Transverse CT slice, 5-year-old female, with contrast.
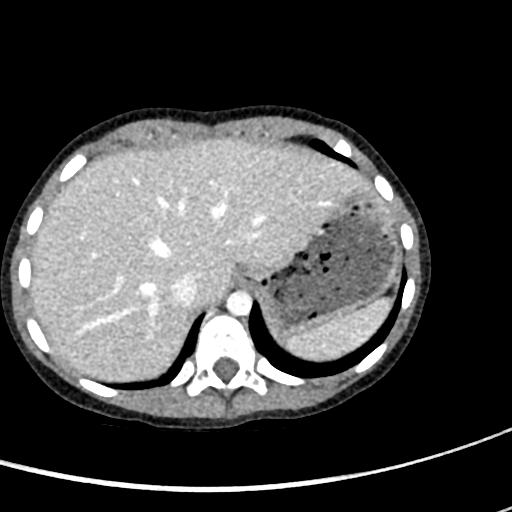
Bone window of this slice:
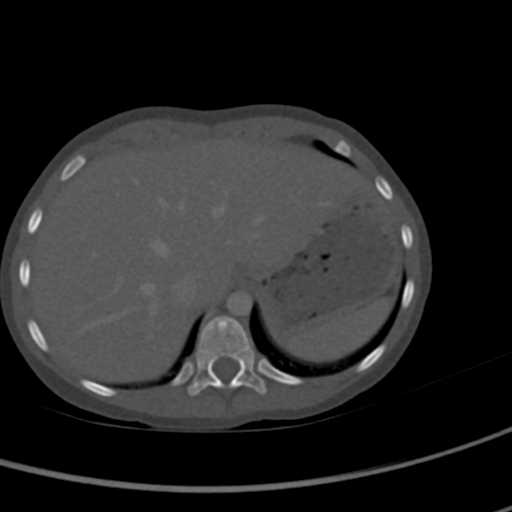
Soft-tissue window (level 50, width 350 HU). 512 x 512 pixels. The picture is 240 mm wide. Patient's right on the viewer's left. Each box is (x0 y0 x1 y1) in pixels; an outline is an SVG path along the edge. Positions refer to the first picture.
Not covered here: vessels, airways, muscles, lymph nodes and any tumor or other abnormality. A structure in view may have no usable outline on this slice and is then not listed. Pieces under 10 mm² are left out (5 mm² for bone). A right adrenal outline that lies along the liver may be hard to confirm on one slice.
Anatomy:
[{"structure": "liver", "location": ["outline M203 140L266 146L331 162L361 174L374 188L344 198L320 218L284 261L272 269L261 272L238 266L232 274L231 288L212 307L200 309L196 305V283L187 276H177L170 285L171 295L176 303L188 307L190 314L177 353L160 373L139 380L105 381L76 371L46 339L32 304V251L52 204L76 177L106 156L167 151Z"]},
{"structure": "right lung", "location": ["outline M196 323L197 326L193 348L191 352L180 361L178 368L176 370H173L174 365L179 360L182 351L188 341V337Z"]},
{"structure": "spinal canal", "location": ["(214 358 237 380)"]},
{"structure": "esophagus", "location": ["(235 269 252 288)"]},
{"structure": "left lung", "location": ["outline M254 308L257 309L263 329L271 343L289 358L308 366L335 364L345 359L365 346L379 332L392 313L394 316L385 336L358 361L334 373L303 376L294 375L279 369L258 350L250 330V315Z", "(314 141 335 156)"]},
{"structure": "stomach", "location": ["outline M374 191L389 207L397 237V268L391 284L357 307L291 333L276 334L260 302L259 277L286 262L318 224L343 201L355 194Z"]},
{"structure": "spleen", "location": ["outline M383 297L390 298L391 304L380 325L363 343L339 357L326 360L307 359L291 352L285 344V340L297 332Z"]},
{"structure": "skeleton", "location": ["(18 258 30 287)", "(27 207 42 234)", "(27 319 49 351)", "(60 154 85 181)", "(80 379 116 396)", "(172 361 193 386)", "outline M216 316H228L242 326L250 340L254 354L253 371L263 380L265 393L260 394L246 385L229 388L228 384L240 367L236 360L227 355L220 356L212 365V371L225 387L218 388L208 385L195 395L188 393V387L198 372L196 353L200 334L203 327Z", "outline M262 358H264L271 366L277 370L298 378L302 380V382L296 385L284 384L261 373L257 370V365Z", "(334 140 350 156)", "(356 344 385 372)", "(375 176 392 200)", "(401 224 413 248)", "(402 279 414 308)"]},
{"structure": "outer skin contour", "location": ["outline M268 104L303 108L352 128L381 155L415 203L428 239L430 278L418 322L398 359L372 385L330 409L306 417L259 421L221 431L157 429L98 415L59 396L35 373L1 319V243L36 180L72 139L124 112L146 107L215 110Z"]}]